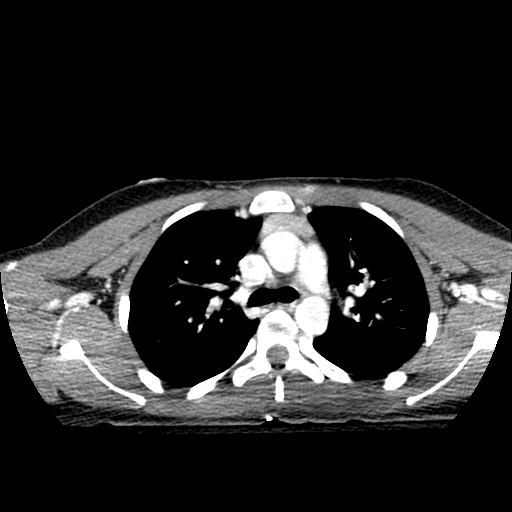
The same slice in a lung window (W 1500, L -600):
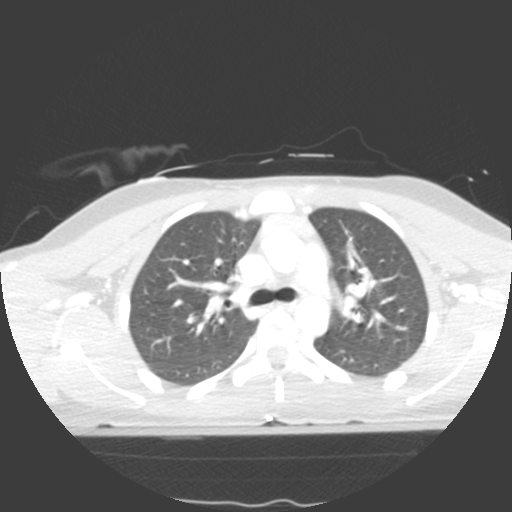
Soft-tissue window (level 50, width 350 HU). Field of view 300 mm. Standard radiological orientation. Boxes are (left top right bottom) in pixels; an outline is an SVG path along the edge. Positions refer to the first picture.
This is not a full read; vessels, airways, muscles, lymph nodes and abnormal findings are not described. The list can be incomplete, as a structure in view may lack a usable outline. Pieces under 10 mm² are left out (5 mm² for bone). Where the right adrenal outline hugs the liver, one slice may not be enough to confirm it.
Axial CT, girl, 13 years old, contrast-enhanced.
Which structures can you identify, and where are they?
- Right lung: outline M215 211L228 212L243 222L258 220L259 228L251 244L225 281H190L177 275L168 287L180 284L211 292L195 324L197 335L213 314L221 324L224 322L221 312L233 308H239L248 320L257 324L243 350L230 365L196 383L180 385L157 375L142 358L130 332V294L156 243L173 224L192 214Z with a hole M190 314L197 320L193 324L185 321Z; (225 300 230 307)
- Thymus: outline M274 213L290 214L303 218L312 228L313 235L309 239H306L296 231L286 228L273 231L263 237L261 240H259L258 235L263 227L265 219Z
- Spinal canal: (266 344 288 366)
- Esophagus: (274 301 296 312)
- Left lung: outline M319 208L357 210L381 221L405 245L421 277L427 299L423 339L411 355L382 375H361L349 371L326 358L314 346V341L327 331L333 310L356 324L362 322L364 318L357 311L358 301L379 282L365 265L359 266L362 260L350 236L345 244L347 268L355 269L361 277L360 281H352L340 289L330 275V254L309 219Z with a hole M374 310L378 311L386 320L378 325L374 323L368 328L367 324Z
- Bones: outline M72 339L78 341L84 353L83 354L101 376L117 388L141 396L145 400L144 403L140 404L130 397L111 389L100 380L82 360L57 359L61 355L59 351L60 348L69 340Z; (118 295 129 331); outline M141 369L148 371L159 380V384L162 389L161 392L153 391L140 379L138 371Z; outline M197 203L202 204L198 209L177 219L164 229H162L167 219L176 212L189 205Z; outline M223 372V375L215 382L211 390L198 398H188V393L194 386Z; outline M277 309L284 311L294 321H297L298 327L293 341L297 344L300 336L305 335L316 352L346 373L349 378L348 382L333 380L325 374L320 382H316L297 368L286 369L285 363L289 352L285 346L277 343L266 350L265 356L270 370L248 378L240 386L235 385L234 372L249 363L257 351L254 349L238 360L250 340L258 341L257 333L263 318Z; (250 191 294 213); (275 376 283 401); outline M363 202L371 204L387 214L398 225L402 234L397 232L382 219L362 207L361 204Z; (384 371 405 390); outline M483 330L496 331L498 333L496 341L491 349H479L467 360L460 370L445 383L431 393L421 397L411 404H408L406 402V400L409 397L421 394L445 379L468 354L473 345L476 333L478 331Z; (426 313 438 345)
- Skin surface: outline M386 176L417 178L440 186L510 231L511 282L505 314L497 334V346L475 388L454 416L444 414L405 421L366 415L327 427H305L291 422L271 428H240L229 424L211 428H137L116 424L102 428H70L56 416L36 388L10 328L0 282L1 254L38 241L99 198L147 178L230 181L269 177L378 179Z